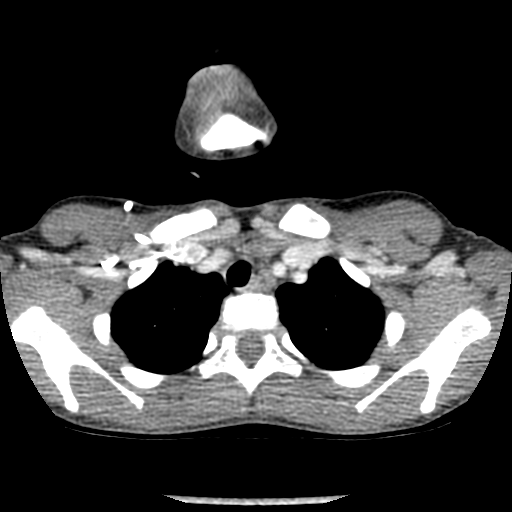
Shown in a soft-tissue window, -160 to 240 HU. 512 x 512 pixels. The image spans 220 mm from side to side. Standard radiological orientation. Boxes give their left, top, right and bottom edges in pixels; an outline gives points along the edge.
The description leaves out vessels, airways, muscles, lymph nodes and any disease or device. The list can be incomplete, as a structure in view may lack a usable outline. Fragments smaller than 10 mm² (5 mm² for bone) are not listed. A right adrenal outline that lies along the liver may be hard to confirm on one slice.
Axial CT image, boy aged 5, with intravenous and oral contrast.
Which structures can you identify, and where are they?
Right lung: outline (164, 262) (197, 274) (214, 272) (230, 287) (221, 299) (217, 319) (209, 328) (201, 356) (190, 366) (173, 373) (155, 373) (137, 366) (114, 339) (111, 329) (112, 310) (118, 300) (146, 281)
Spinal canal: outline (247, 332) (257, 334) (260, 337) (264, 347) (262, 355) (258, 359) (253, 361) (244, 361) (239, 358) (236, 353) (235, 348) (238, 337)
Esophagus: left=249, top=272, right=275, bottom=292
Left lung: outline (323, 258) (333, 259) (354, 282) (374, 295) (383, 312) (381, 332) (368, 356) (360, 364) (345, 369) (326, 369) (312, 362) (294, 344) (280, 319) (276, 297) (278, 288) (286, 283) (305, 283) (310, 270)
Bones: outline (33, 306) (42, 308) (45, 314) (65, 331) (76, 347) (116, 383) (140, 397) (143, 400) (142, 406) (138, 408) (104, 375) (89, 366) (73, 363) (69, 367) (68, 379) (78, 406) (76, 411) (68, 409) (59, 389) (47, 375) (36, 349) (27, 343) (19, 342) (13, 335) (12, 324) (23, 312); left=93, top=314, right=109, bottom=344; outline (126, 366) (131, 366) (145, 372) (155, 374) (159, 376) (160, 379) (157, 384) (153, 387) (138, 387) (126, 379) (126, 377) (123, 374) (122, 368); left=127, top=260, right=157, bottom=287; outline (202, 209) (209, 210) (216, 219) (216, 222) (210, 227) (190, 234) (182, 238) (178, 242) (158, 240) (154, 237) (152, 232) (154, 228) (162, 222) (174, 216) (190, 214); outline (268, 334) (275, 338) (280, 350) (301, 367) (298, 375) (274, 371) (259, 381) (250, 391) (234, 375) (228, 372) (221, 371) (213, 373) (208, 377) (202, 376) (199, 366) (209, 360) (220, 349) (222, 339) (225, 336) (231, 335) (234, 337) (236, 355) (247, 368) (251, 369) (265, 353) (265, 337); outline (225, 115) (231, 115) (249, 126) (259, 130) (265, 134) (265, 138) (256, 138) (251, 143) (244, 146) (212, 150) (206, 149) (202, 145) (201, 139) (218, 120); left=204, top=332, right=217, bottom=353; outline (246, 292) (271, 296) (274, 299) (277, 316) (275, 324) (272, 327) (238, 330) (234, 330) (233, 327) (225, 327) (227, 324) (223, 320) (223, 311) (226, 300) (230, 297) (239, 296); outline (296, 204) (304, 205) (320, 215) (328, 223) (329, 228) (323, 237) (316, 238) (305, 236) (291, 231) (287, 231) (279, 226) (279, 223) (282, 218) (289, 209); left=282, top=333, right=303, bottom=358; outline (369, 365) (376, 366) (377, 372) (367, 383) (359, 387) (340, 386) (336, 382) (332, 373); left=340, top=258, right=370, bottom=286; outline (470, 308) (486, 318) (491, 327) (487, 335) (471, 342) (462, 350) (450, 372) (453, 376) (447, 377) (440, 386) (431, 411) (423, 412) (420, 409) (429, 385) (428, 373) (422, 368) (400, 376) (363, 410) (358, 411) (355, 407) (358, 402) (371, 394) (402, 367) (419, 357) (453, 319); left=385, top=313, right=404, bottom=346
Skin surface: outline (384, 190) (416, 194) (457, 224) (510, 247) (511, 253) (507, 301) (510, 305) (483, 372) (457, 407) (417, 427) (377, 434) (334, 435) (268, 425) (242, 425) (183, 434) (146, 435) (76, 425) (56, 413) (40, 393) (20, 355) (1, 305) (4, 301) (0, 272) (1, 235) (30, 225) (54, 204) (67, 198) (101, 195) (147, 203) (216, 200) (245, 205) (290, 197) (344, 197); outline (215, 60) (230, 62) (246, 72) (271, 113) (274, 123) (272, 136) (265, 146) (250, 155) (226, 160) (203, 159) (185, 151) (176, 138) (176, 119) (186, 88) (197, 72)